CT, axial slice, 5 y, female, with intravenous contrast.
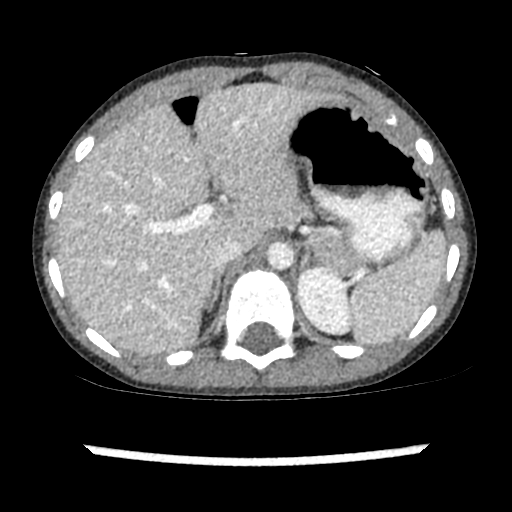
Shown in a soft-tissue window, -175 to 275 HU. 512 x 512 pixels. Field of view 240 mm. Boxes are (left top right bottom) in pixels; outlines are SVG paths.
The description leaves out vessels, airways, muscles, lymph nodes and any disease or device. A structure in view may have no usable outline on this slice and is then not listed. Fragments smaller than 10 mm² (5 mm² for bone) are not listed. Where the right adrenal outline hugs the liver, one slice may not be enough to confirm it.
On this slice:
- Spinal canal: outline M256 321H264L270 323L273 325L277 332V345L272 350L263 354H257L250 351L245 346L243 341V333L246 327L249 324Z
- Liver: outline M258 82L307 92L339 93L346 98L319 101L303 107L287 128L285 152L298 171L303 221L265 230L249 251L215 266L194 343L176 351L148 356L134 355L117 348L79 313L68 294L58 262L56 226L72 177L111 130L147 108L166 104L180 123L190 130L195 125L198 105L205 94Z
- Spleen: outline M434 228L442 231L446 241L443 278L434 297L412 326L399 337L379 344L357 341L352 333L354 314L351 293L354 287L369 274L410 253Z
- Stomach: outline M329 102H344L361 110L408 148L425 171L428 208L421 233L409 251L388 263L373 266L358 254L317 203L308 188L305 170L292 161L288 152V133L298 115L307 108Z
- Pancreas: outline M312 232H325L338 239L362 260L364 263L363 268L349 274H343L327 265L314 262V252L307 241L308 234Z
- Large intestine: outline M190 94L198 95L199 100L195 110L194 123L191 127H188L179 119L170 106L169 102L180 96Z
- Right adrenal gland: (206 263 226 311)
- Left adrenal gland: (299 250 310 271)
- Left kidney: outline M315 267L328 268L337 273L343 280L347 288L352 313V328L348 333L338 336L327 334L316 328L306 317L298 299V280L303 272Z
- Skeleton: (48 258 64 296); (49 191 62 218); (75 136 94 161); (85 328 119 357); (166 350 192 365); outline M258 269L272 272L284 283L293 312L291 335L288 340L293 355L275 359L261 369L244 359H227L222 354L228 342L225 318L232 289L243 274Z with a hole M254 321H266L271 324L278 334L286 339V343L262 356L237 346L235 341Z; (333 345 363 358); (409 305 436 338); (415 138 433 164); (441 188 454 218); (446 244 459 280)
- Outer skin contour: outline M287 52L327 56L371 72L422 117L442 144L462 182L475 225L473 275L459 313L443 337L413 364L388 379L346 391L229 400L149 391L110 377L66 342L53 323L38 288L32 254L33 226L40 193L50 170L77 130L110 96L151 70L198 56Z